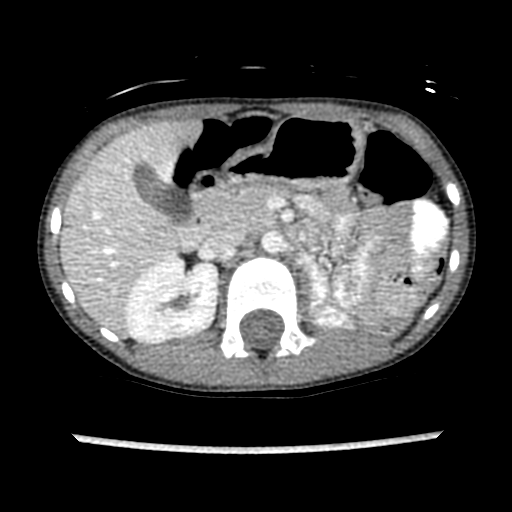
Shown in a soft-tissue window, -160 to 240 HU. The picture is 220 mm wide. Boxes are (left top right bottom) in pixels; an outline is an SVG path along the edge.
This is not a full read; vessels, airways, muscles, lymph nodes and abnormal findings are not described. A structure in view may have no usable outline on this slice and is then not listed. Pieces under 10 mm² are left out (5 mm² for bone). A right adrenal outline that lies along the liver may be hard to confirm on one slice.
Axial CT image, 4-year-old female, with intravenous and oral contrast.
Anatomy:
Spinal canal at (238 308 285 349). Liver: outline M180 119L198 120L201 125L182 150L171 177L163 179L140 162L135 164L133 171V181L139 193L164 214L176 232L179 254L176 258L150 265L134 279L124 304L125 322L130 334L121 337L103 327L84 310L68 281L60 256L64 210L86 168L110 142L146 124Z. Gallbladder at outline M138 164L149 168L162 181L179 188L187 195L191 205V212L185 221L178 222L171 218L139 189L135 181V170Z. Stomach at outline M302 114L346 117L359 124V156L348 180L328 186L303 187L268 180L236 182L228 176V168L264 147L282 121Z. The pancreas is at outline M255 184H265L269 186L272 190L271 194L252 218L242 239L238 243L229 241L223 237L220 232L226 210L239 192Z. Duodenum: (181 173 224 251). Small intestine at outline M342 187L365 209L394 208L426 199L445 211L450 226L449 241L445 249L431 254L425 263L418 287L426 299L416 315L405 310H391L377 321L375 329L359 332L319 327L309 320L310 279L287 242L284 228L298 215L292 202L294 194H321Z. Large intestine: outline M252 114L270 115L276 119L270 135L260 146L223 165L200 172L185 187L177 182L175 170L178 161L201 130L206 118L234 119Z; outline M365 124L383 126L416 149L433 171L443 191V199L433 201L422 197L390 207H371L358 202L352 191V180L362 156Z; (377 312 412 338); (420 253 445 293). Right kidney: outline M174 259L183 260L190 268L201 261L215 265L217 295L213 320L196 334L170 341L148 343L135 339L126 317L130 291L143 271Z. The bones are at (50 208 60 233); (62 282 74 302); (101 328 117 341); outline M256 258L279 262L291 276L295 290L297 327L308 339L314 340L297 354L288 350L284 355H277L282 348L280 340L285 328L284 321L276 311L264 307L245 313L239 321L242 348L247 355L237 357L232 354L227 357L222 350L230 282L238 267Z; (424 304 438 318); (447 184 459 204); (449 250 459 270). Skin surface: outline M195 97H344L369 100L411 114L437 137L457 165L471 197L475 253L469 281L459 303L424 346L390 367L328 385L293 391L210 393L177 389L135 377L103 358L67 325L45 289L37 255L40 213L58 167L90 129L112 114L148 102Z.